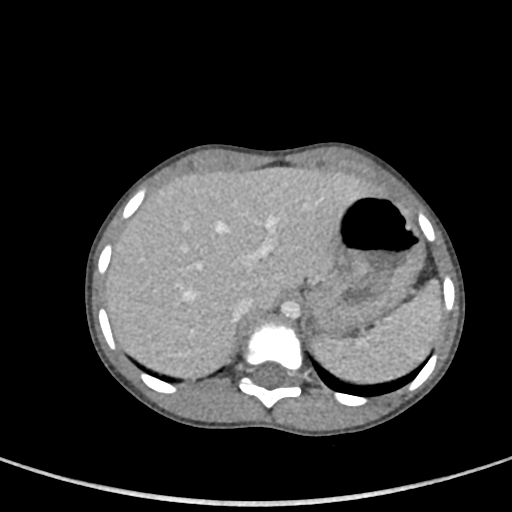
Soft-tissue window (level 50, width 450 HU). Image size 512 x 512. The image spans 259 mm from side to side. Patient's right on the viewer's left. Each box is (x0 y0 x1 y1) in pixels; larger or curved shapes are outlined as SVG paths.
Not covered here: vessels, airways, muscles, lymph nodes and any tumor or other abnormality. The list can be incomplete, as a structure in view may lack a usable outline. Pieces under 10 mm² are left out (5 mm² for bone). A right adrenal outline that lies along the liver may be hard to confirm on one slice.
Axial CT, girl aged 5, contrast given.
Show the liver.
Outline M278 166L345 174L369 182L385 192L354 194L342 204L333 225L335 264L328 275L317 283H303L284 289L268 309L247 313L237 325L231 356L211 373L197 378L178 377L152 369L131 356L119 344L112 330L106 308L105 283L116 243L142 202L158 187L186 174Z.
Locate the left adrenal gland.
At (306 323 312 347).
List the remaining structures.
- Spinal canal: (253 361 285 388)
- Left lung: outline M322 375H325L342 384L358 388H366L372 386H388L393 383L401 382L406 379L407 380L396 389L387 391L385 393H379L376 395H355L353 393H345L343 391H337L333 389L325 383L322 378Z
- Spleen: outline M432 278L439 281L442 296L439 328L433 347L411 370L384 382L357 383L335 375L315 356L313 346L318 333L331 338H348L365 332L397 311Z
- Stomach: outline M364 194L389 196L408 211L423 238L425 260L412 288L392 309L355 331L331 335L314 321L306 295L309 289L324 282L335 271L338 215L350 199Z
- Skeleton: (98 247 111 271); (100 311 113 346); (124 192 143 216); (142 375 173 393); outline M244 379H247L253 384L267 390H273L277 388H297L299 390V393L296 396L282 397L273 404L268 406L265 405L256 396L246 393L241 389L240 385Z; (248 324 301 369); (336 394 363 405); (411 358 435 388); (419 216 433 239); (444 279 453 307)
- Outer skin contour: outline M324 142L357 146L393 167L426 201L449 237L461 271L464 318L457 348L441 378L425 395L394 417L368 429L342 435L309 436L262 427H197L170 419L145 405L106 368L88 327L86 266L92 243L111 209L144 174L164 160L195 146L227 144L283 149Z